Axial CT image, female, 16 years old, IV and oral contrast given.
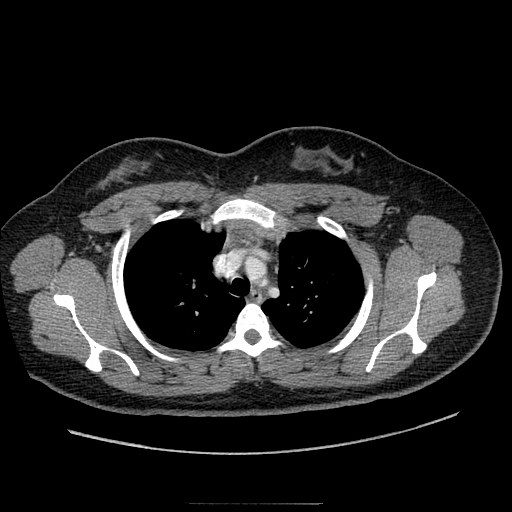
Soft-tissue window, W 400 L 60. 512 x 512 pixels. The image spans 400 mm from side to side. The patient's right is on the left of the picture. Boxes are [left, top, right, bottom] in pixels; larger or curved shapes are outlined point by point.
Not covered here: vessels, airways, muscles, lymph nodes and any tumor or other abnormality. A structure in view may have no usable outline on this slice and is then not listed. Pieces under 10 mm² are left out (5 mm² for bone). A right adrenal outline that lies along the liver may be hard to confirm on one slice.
Structures:
| Organ or tissue | Where |
|---|---|
| Right breast | outline 146,137 176,140 207,150 216,157 217,168 211,176 200,179 137,183 77,213 60,212 56,205 58,188 77,165 107,146 |
| Right lung | outline 169,220 190,220 208,235 222,235 223,242 211,259 209,271 228,287 237,278 249,284 244,295 227,291 243,306 223,338 206,349 171,347 153,339 138,324 128,303 124,286 126,259 153,226 with a hole 193,277 196,278 196,287 192,290 189,286 |
| Vertebral canal | [245, 330, 260, 343] |
| Left breast | outline 300,126 336,128 376,143 386,152 391,163 388,176 376,184 353,184 266,175 249,166 247,153 257,139 |
| Esophagus | [249, 288, 261, 302] |
| Left lung | outline 308,232 325,232 345,244 361,273 363,295 356,311 340,331 321,343 300,347 276,328 262,305 280,296 280,245 289,234 with a hole 306,257 308,263 299,270 297,266 302,266 |
| Bone | outline 55,294 70,295 74,300 74,309 76,317 84,331 96,343 105,339 108,343 109,348 125,354 129,357 137,368 138,374 135,375 133,373 127,362 120,355 105,350 102,350 98,354 98,359 101,366 101,369 99,371 94,371 87,367 85,363 91,352 90,345 85,336 75,324 71,312 66,307 59,306 53,300 53,296; outline 127,231 129,232 129,237 122,269 123,294 127,308 131,318 145,341 157,352 172,358 172,360 164,359 146,348 126,325 117,306 111,275 113,252 116,244; outline 172,210 181,212 178,215 168,219 156,222 153,221 158,216; [213, 199, 274, 227]; outline 248,304 255,304 259,307 265,316 269,327 269,336 278,343 274,347 266,348 255,356 250,355 240,349 221,350 220,347 222,345 235,337 238,317 with a hole 252,328 255,329 262,337 256,344 253,345 249,344 244,337 245,332; outline 320,217 327,218 338,224 342,228 345,235 340,237 322,227 317,220; outline 370,285 372,292 372,304 364,326 355,338 345,347 337,351 331,351 341,342 353,326 358,316 362,303 368,294 368,289; outline 432,272 436,274 436,279 432,285 424,290 422,294 419,301 419,312 416,324 418,337 426,345 425,348 419,353 414,353 412,351 413,340 411,336 407,332 397,333 389,338 383,344 374,360 373,366 369,371 367,371 366,367 372,356 374,348 382,340 405,327 412,318 417,303 417,280 420,276 |
| Body surface (skin) | outline 296,126 337,128 368,138 407,162 439,176 477,207 499,251 501,288 491,328 468,359 440,379 398,397 330,409 236,417 128,415 106,411 67,397 30,374 14,338 1,291 1,229 15,213 49,191 87,157 123,140 169,138 216,152 231,152 271,132 |